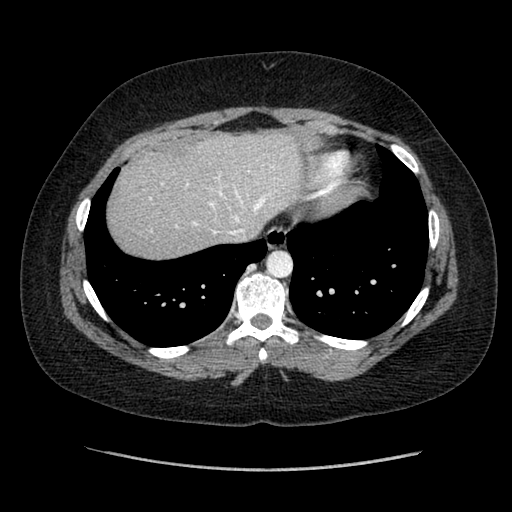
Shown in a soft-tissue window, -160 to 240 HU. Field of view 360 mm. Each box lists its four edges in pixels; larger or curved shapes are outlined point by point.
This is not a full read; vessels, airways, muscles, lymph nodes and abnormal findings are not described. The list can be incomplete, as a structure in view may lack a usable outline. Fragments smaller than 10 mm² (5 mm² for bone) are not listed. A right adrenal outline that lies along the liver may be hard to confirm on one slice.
Pediatric CT, axial slice, male, 13 years old, IV and oral contrast given.
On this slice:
Right lung: outline (114, 172) (116, 175) (105, 199) (103, 219) (111, 241) (126, 256) (148, 262) (165, 262) (215, 246) (234, 246) (258, 240) (265, 243) (263, 256) (245, 266) (233, 286) (225, 316) (208, 333) (180, 345) (150, 345) (122, 328) (102, 304) (88, 276) (84, 232) (92, 201) with a hole (181, 301) (186, 303) (182, 310) (177, 307); about 63.9 cm² on this slice
Liver: outline (258, 132) (281, 132) (291, 136) (298, 145) (300, 171) (293, 204) (271, 216) (255, 236) (246, 241) (221, 242) (164, 259) (138, 257) (116, 243) (108, 228) (106, 207) (116, 179) (131, 160) (151, 150) (179, 151) (213, 136); about 91.9 cm² on this slice
Spinal canal: outline (258, 314) (264, 314) (269, 318) (270, 323) (267, 327) (261, 329) (254, 326) (252, 319) (254, 316)
Esophagus: outline (276, 225) (282, 226) (285, 229) (285, 243) (282, 247) (273, 249) (270, 248) (267, 244) (266, 233) (272, 226); about 2.0 cm² on this slice
Left lung: outline (379, 147) (390, 152) (406, 167) (419, 186) (427, 212) (423, 278) (409, 306) (382, 331) (357, 339) (330, 335) (305, 323) (294, 310) (290, 300) (294, 259) (288, 248) (288, 234) (301, 225) (315, 226) (352, 208) (373, 204) (380, 197) (384, 179) with a hole (372, 277) (378, 281) (374, 286) (369, 282) with a hole (329, 287) (336, 290) (332, 296) (327, 292) with a hole (317, 289) (324, 294) (321, 298) (315, 294); about 82.4 cm² on this slice
Heart: outline (318, 142) (337, 143) (353, 151) (365, 166) (367, 184) (363, 194) (343, 209) (321, 219) (307, 220) (294, 215) (294, 208) (300, 189) (304, 150) (309, 144); about 21.6 cm² on this slice
Skeleton: outline (86, 199) (89, 201) (89, 208) (83, 228) (80, 229) (76, 222) (76, 214) (81, 203); outline (85, 281) (90, 285) (93, 290) (103, 310) (105, 319) (95, 309) (88, 299) (84, 291); outline (177, 346) (184, 346) (187, 348) (187, 350) (184, 353) (171, 358) (159, 357) (154, 355) (150, 351) (152, 348) (172, 348); outline (255, 274) (276, 280) (282, 286) (284, 300) (281, 322) (286, 328) (296, 332) (294, 335) (297, 340) (293, 343) (286, 341) (279, 335) (271, 335) (263, 340) (246, 335) (234, 339) (230, 343) (227, 342) (229, 335) (243, 323) (243, 320) (238, 316) (239, 310) (236, 295) (238, 285) (246, 277) (250, 278) with a hole (258, 312) (266, 313) (272, 319) (271, 325) (263, 330) (254, 327) (249, 322) (249, 319); left=259, top=349, right=266, bottom=359; outline (324, 336) (331, 336) (344, 340) (362, 341) (365, 342) (365, 344) (354, 350) (346, 350) (331, 346) (326, 343) (321, 339); outline (393, 145) (402, 148) (414, 159) (417, 165) (417, 171) (412, 170) (398, 157) (392, 149); outline (426, 288) (427, 296) (422, 306) (408, 322) (403, 324) (413, 302) (420, 292); outline (430, 212) (434, 212) (436, 214) (439, 224) (437, 241) (433, 247) (431, 245) (429, 234)
Outer skin contour: outline (277, 50) (337, 58) (387, 78) (415, 101) (467, 169) (487, 209) (497, 258) (495, 320) (482, 360) (464, 381) (430, 401) (388, 413) (302, 429) (275, 425) (224, 429) (153, 421) (101, 407) (67, 392) (45, 373) (34, 357) (20, 305) (24, 236) (36, 198) (52, 168) (94, 109) (131, 78) (184, 60)